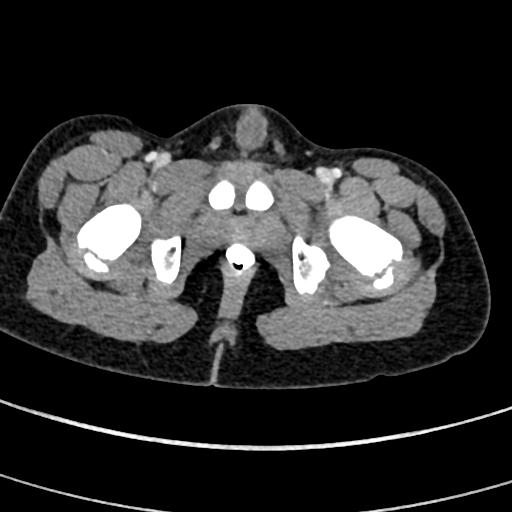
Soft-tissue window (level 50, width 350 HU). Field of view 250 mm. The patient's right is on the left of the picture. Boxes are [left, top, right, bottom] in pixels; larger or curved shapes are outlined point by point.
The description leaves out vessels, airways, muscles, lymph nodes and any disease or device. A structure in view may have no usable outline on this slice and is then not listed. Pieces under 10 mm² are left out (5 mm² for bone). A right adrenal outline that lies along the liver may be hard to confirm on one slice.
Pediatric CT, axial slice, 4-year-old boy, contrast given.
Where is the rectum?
Outline 234,243 247,248 251,251 255,258 252,267 242,274 234,274 229,271 224,261 225,250 228,246.
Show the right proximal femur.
Outline 117,204 127,204 137,212 140,220 140,230 137,236 117,257 100,260 108,269 104,272 99,272 87,265 84,256 88,252 85,248 79,246 78,233 99,213.
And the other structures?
Left proximal femur: outline 346,216 354,216 368,222 399,243 400,257 397,261 391,262 392,281 386,287 376,287 373,284 378,279 375,275 362,273 331,243 328,234 329,225 337,218
Other bones: outline 175,236 179,237 180,239 180,259 178,272 175,278 170,283 163,282 159,280 156,276 151,255 152,245 156,240 167,240; outline 224,180 231,184 233,187 233,202 227,208 216,209 210,204 209,194 220,182; outline 257,181 265,185 273,198 273,201 270,206 264,210 252,209 246,205 247,191; outline 298,236 308,246 318,247 325,254 329,264 325,270 323,278 318,282 317,287 312,293 300,293 296,289 293,280 292,245
Skin surface: outline 237,104 271,108 307,137 325,146 378,148 400,154 426,167 445,183 473,230 489,282 487,323 479,339 469,349 428,369 382,377 351,387 259,393 174,387 118,377 61,361 1,335 1,199 44,135 62,122 89,114 122,116 154,132 167,134 218,109